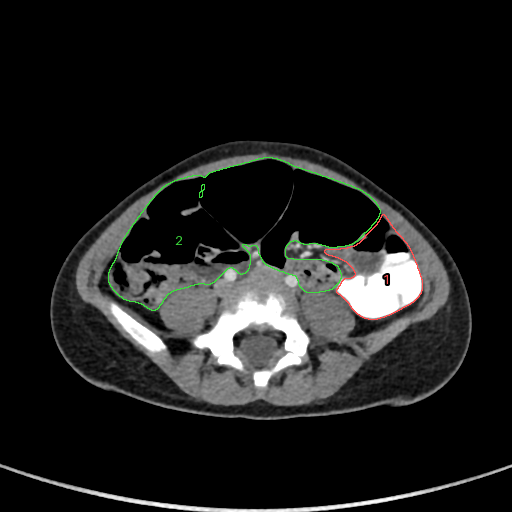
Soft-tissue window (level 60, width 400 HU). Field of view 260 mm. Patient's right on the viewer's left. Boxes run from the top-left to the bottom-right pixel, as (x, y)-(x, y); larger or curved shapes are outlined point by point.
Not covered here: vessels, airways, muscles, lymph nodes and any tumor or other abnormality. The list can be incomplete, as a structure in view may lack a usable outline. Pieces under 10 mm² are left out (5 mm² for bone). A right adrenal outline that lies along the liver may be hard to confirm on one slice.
CT, axial slice, female aged 6, with contrast.
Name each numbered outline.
1: small intestine
2: large intestine
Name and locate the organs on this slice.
[{"structure": "small intestine", "location": ["outline (382, 214) (409, 246) (422, 279) (422, 290) (413, 302) (401, 309) (384, 317) (368, 319) (357, 314) (336, 292) (344, 278) (355, 274) (353, 269) (324, 250) (355, 245)"]},
{"structure": "large intestine", "location": ["outline (263, 157) (277, 158) (351, 185) (368, 194) (378, 205) (378, 218) (352, 244) (328, 247) (294, 240) (286, 246) (288, 258) (322, 259) (337, 265) (341, 278) (332, 289) (304, 291) (294, 275) (266, 265) (257, 247) (245, 244) (242, 245) (250, 254) (249, 268) (245, 273) (240, 274) (230, 267) (210, 284) (199, 283) (174, 290) (155, 310) (123, 299) (112, 289) (108, 272) (120, 244) (163, 186) (180, 178) (204, 177) (209, 172)"]},
{"structure": "bones", "location": ["outline (113, 306) (119, 308) (142, 326) (152, 332) (161, 341) (163, 347) (157, 351) (152, 351) (135, 339) (124, 328) (114, 315) (112, 311)", "outline (271, 296) (281, 302) (281, 313) (293, 319) (307, 338) (305, 352) (298, 363) (275, 369) (278, 362) (287, 353) (286, 334) (267, 322) (250, 323) (233, 335) (233, 354) (241, 364) (238, 368) (221, 363) (209, 348) (196, 344) (198, 337) (210, 332) (222, 315) (234, 313) (238, 304) (246, 297) (263, 304)", "(254, 372)-(270, 385)"]},
{"structure": "skin surface", "location": ["outline (245, 140) (299, 144) (337, 158) (406, 207) (446, 248) (465, 285) (471, 331) (461, 364) (441, 388) (424, 399) (405, 405) (317, 417) (244, 419) (177, 411) (125, 397) (88, 382) (69, 365) (54, 338) (50, 305) (58, 273) (74, 245) (124, 198) (179, 162) (207, 148)"]}]